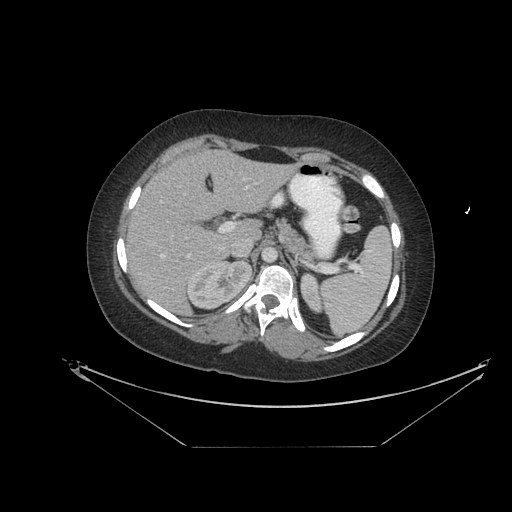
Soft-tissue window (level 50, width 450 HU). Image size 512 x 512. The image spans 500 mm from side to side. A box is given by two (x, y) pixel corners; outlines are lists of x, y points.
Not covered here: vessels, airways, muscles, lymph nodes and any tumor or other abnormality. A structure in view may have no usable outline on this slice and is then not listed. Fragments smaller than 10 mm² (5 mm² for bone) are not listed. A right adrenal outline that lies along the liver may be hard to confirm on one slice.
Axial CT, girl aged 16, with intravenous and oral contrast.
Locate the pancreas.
Outline (279, 217) (284, 218) (303, 238) (313, 259) (312, 264) (310, 265) (306, 263) (286, 249) (284, 245) (284, 238) (278, 230) (276, 224) (276, 220).
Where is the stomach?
At (268, 188)-(286, 208); outline (304, 163) (329, 169) (335, 175) (343, 192) (341, 236) (333, 257) (328, 260) (319, 259) (312, 253) (309, 237) (299, 223) (304, 212) (291, 200) (287, 191) (291, 177).
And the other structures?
- Spinal canal: (262, 295)-(278, 307)
- Liver: outline (212, 149) (222, 149) (269, 164) (299, 163) (258, 212) (226, 210) (222, 213) (227, 221) (243, 218) (262, 220) (261, 235) (245, 257) (228, 255) (192, 271) (187, 278) (185, 294) (193, 315) (179, 315) (153, 301) (134, 280) (126, 258) (127, 228) (142, 191) (159, 170) (183, 156)
- Spleen: outline (378, 225) (387, 228) (391, 243) (390, 274) (385, 291) (375, 311) (363, 325) (337, 336) (332, 331) (329, 317) (324, 310) (320, 284) (326, 279) (358, 269) (364, 243) (371, 229)
- Large intestine: (342, 205)-(360, 233)
- Left adrenal gland: outline (285, 253) (288, 253) (288, 255) (294, 262) (301, 264) (307, 270) (298, 264) (295, 267) (297, 274)
- Right kidney: (187, 260)-(251, 308)
- Left kidney: (300, 273)-(322, 312)
- Bones: (117, 239)-(126, 270); outline (138, 187) (140, 189) (140, 194) (134, 206) (130, 208) (128, 206) (130, 197) (134, 190); outline (148, 300) (153, 301) (168, 311) (184, 324) (191, 325) (180, 325) (168, 319) (154, 310) (147, 302); outline (269, 266) (279, 266) (291, 276) (292, 297) (297, 300) (298, 311) (304, 325) (302, 331) (296, 328) (289, 315) (287, 317) (282, 315) (277, 316) (274, 312) (271, 312) (274, 317) (265, 326) (262, 335) (260, 333) (260, 321) (255, 304) (247, 307) (242, 304) (231, 312) (227, 311) (251, 285) (254, 284) (257, 286) (259, 284) (261, 273) with a hole (267, 293) (274, 294) (279, 300) (279, 304) (266, 315) (261, 313) (260, 310) (264, 306) (261, 297); outline (358, 332) (361, 332) (363, 334) (356, 342) (334, 351) (328, 351) (324, 349) (328, 346) (332, 346) (345, 337); outline (366, 175) (370, 176) (381, 188) (383, 193) (382, 197) (376, 195) (365, 185) (363, 178); outline (396, 275) (399, 280) (397, 291) (392, 301) (388, 305) (388, 293) (390, 290) (392, 280); (391, 223)-(400, 246)
- Skin surface: outline (204, 108) (254, 114) (307, 114) (342, 120) (369, 133) (395, 157) (423, 202) (431, 225) (435, 256) (427, 310) (413, 339) (398, 355) (380, 365) (345, 375) (302, 383) (275, 383) (193, 369) (167, 361) (136, 347) (110, 325) (94, 295) (86, 263) (86, 234) (96, 196) (112, 169) (145, 134) (173, 116)